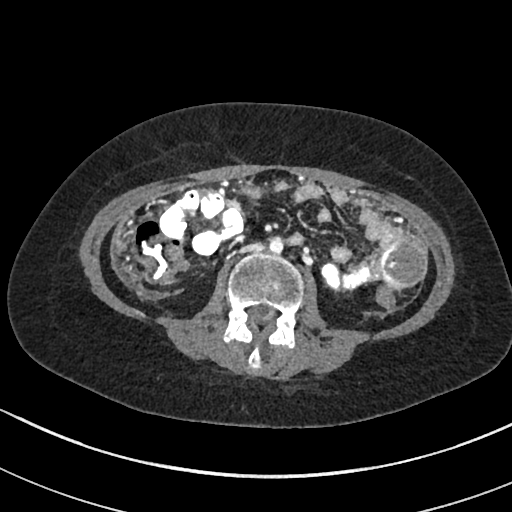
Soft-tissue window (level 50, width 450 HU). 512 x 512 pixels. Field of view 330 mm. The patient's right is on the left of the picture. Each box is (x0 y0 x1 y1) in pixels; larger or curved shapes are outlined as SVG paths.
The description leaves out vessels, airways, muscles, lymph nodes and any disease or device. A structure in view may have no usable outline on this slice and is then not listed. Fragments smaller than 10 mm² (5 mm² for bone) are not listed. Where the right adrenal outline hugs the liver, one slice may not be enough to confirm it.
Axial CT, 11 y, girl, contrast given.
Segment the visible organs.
Small intestine at outline M196 188H208L218 192L226 199L236 200L242 210V232L223 240L210 255L196 253L192 249L191 240L203 230H218L222 225L217 217L210 220L203 216L189 218L186 229L180 238L164 235L159 223L161 215L167 208L186 191Z; (238 185 262 199); (274 180 289 191); (285 232 304 246); (294 184 321 203); (318 208 332 222); outline M363 208L374 211L389 225L404 229L423 246L427 265L419 282L395 289L386 281L369 280L348 291H336L324 283L319 271L322 264L330 260L332 246H343L352 251L349 261L340 266L344 271L359 265L370 252L380 246L378 240L372 241L364 234L366 225L359 222Z; (331 191 348 205). Large intestine: (130 218 190 284); (376 284 394 308). Bones: outline M253 251L277 254L299 271L303 282V298L294 313L293 347L270 343L269 337L277 329L276 322L282 312L273 305L261 303L243 308L247 314L244 323L251 333V339L248 342L235 338L224 340L232 310L225 293L227 273L240 259Z; (248 348 259 367). Skin surface at outline M219 102L298 104L354 112L400 128L436 152L473 195L510 273V352L493 369L471 383L407 409L356 423L307 428L210 425L143 413L76 385L31 358L19 343L10 323L7 290L18 251L50 198L94 151L129 128L167 112Z.